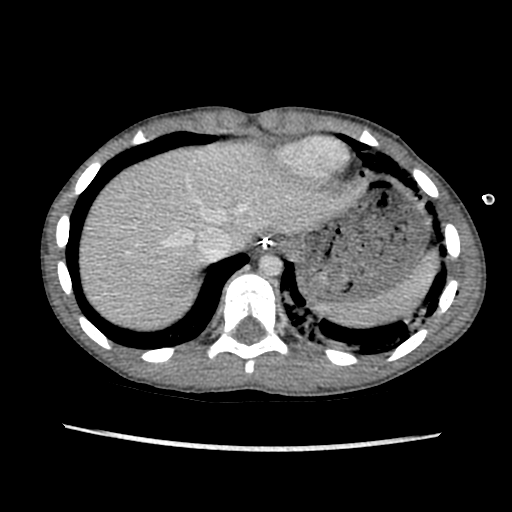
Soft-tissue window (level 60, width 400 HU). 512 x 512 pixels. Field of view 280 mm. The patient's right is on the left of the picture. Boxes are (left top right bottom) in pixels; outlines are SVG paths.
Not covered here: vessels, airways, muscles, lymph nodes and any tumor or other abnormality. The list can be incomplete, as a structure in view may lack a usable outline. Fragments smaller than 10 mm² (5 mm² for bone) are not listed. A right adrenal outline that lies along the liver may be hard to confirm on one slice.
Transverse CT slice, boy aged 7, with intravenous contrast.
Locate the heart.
Outline M312 134L333 135L343 141L350 150L351 157L347 173L333 185L312 187L300 184L288 177L273 159L272 153L275 147L294 138Z.
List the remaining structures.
- Right lung: outline M180 131L209 134L214 139L209 143L181 145L128 165L102 187L91 203L77 248L79 282L87 302L115 326L135 332H156L176 323L191 309L210 265L240 253L246 254L249 260L226 280L213 315L196 337L154 349L129 347L108 338L78 305L66 263L70 216L78 197L107 161L129 148Z
- Liver: outline M232 142L257 145L277 171L297 186L314 190L354 189L355 197L338 212L299 231L286 234L265 229L254 233L244 249L204 269L192 303L179 318L163 327L136 330L106 319L88 299L79 265L82 232L98 195L119 173L142 160L185 147Z
- Vertebral canal: (235 319 263 342)
- Esophagus: (254 232 279 252)
- Left lung: outline M285 260L294 264L299 289L310 308L318 315L349 327H369L400 319L408 325L409 336L391 351L380 355H356L338 342L316 343L306 339L291 326L281 304L278 278Z; outline M338 134L351 136L392 156L410 172L419 188L420 196L407 193L393 205L384 208L378 207L368 190V180L352 167L350 152L339 139Z; outline M442 263L444 264L447 270L446 283L439 296L438 306L436 310L430 316H426L420 307V304Z; outline M429 201L434 205L436 215L439 221L442 235L441 242L445 248L444 256H442L438 249L430 242L433 218L426 209V203Z
- Stomach: outline M375 176L398 184L419 202L429 225L426 245L406 277L388 291L341 305L321 303L305 290L284 242L289 236L310 230L344 211Z
- Spleen: outline M435 248L438 250V264L433 279L417 307L404 317L381 325L347 327L328 319L320 311L321 305L336 307L358 304L394 290L411 275L424 254Z
- Bone: (56 215 69 246); (57 262 71 293); outline M93 163L99 164V168L85 188L79 193H76L75 185L79 177Z; outline M82 317L94 326L105 337L109 346L108 348L103 347L93 340L82 329L79 320Z; (133 131 146 143); (143 348 172 362); outline M224 334L234 339L238 343H242L248 346L254 343H258L264 338L274 334L285 345L287 349L284 353L276 350H271L265 351L256 356L248 358H243L230 351H221L211 358L208 355L211 346Z; (224 274 275 331); (245 360 253 372); (327 349 355 366); (360 131 377 145); outline M420 330H425L426 334L422 341L415 348L394 360H391L389 358L402 343Z; outline M414 170L421 171L430 179L436 187V196H431L422 189L414 177Z; outline M452 280L457 283L453 300L447 309L440 313V298L450 281Z; (445 224 460 256)
- Body surface (skin): outline M201 106H224L244 111L283 106L331 110L365 118L397 135L453 189L467 208L479 235L485 257V292L467 330L451 345L391 381L360 391L319 397H288L252 391L192 394L159 389L121 377L84 350L57 319L44 289L40 247L48 211L75 171L115 135L146 118Z